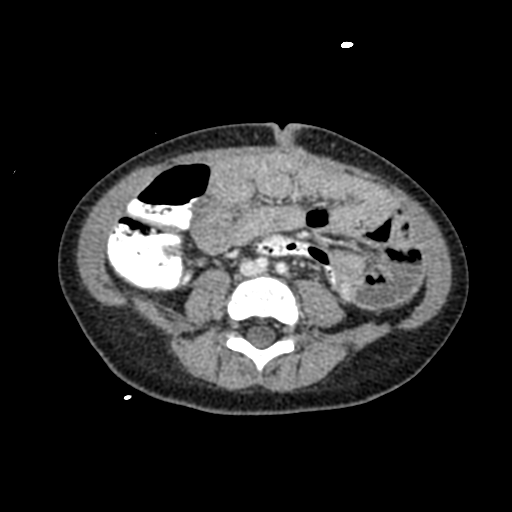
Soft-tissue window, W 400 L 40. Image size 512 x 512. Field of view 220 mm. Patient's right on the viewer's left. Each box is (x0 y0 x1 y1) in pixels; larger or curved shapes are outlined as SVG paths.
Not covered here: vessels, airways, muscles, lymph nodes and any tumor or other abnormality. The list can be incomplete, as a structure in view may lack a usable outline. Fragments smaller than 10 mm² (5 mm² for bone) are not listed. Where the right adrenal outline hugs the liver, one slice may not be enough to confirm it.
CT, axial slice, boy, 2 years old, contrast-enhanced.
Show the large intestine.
Outline M183 161H205L212 169L206 195L191 207L189 226L182 244L183 262L192 269V277L178 291L156 293L137 289L118 278L108 264L106 244L110 230L133 196L161 168Z; outline M274 233L299 238L328 250L331 256L337 291L333 292L330 289L322 266L311 259L291 255L266 257L258 255L251 250L250 246L258 238Z; about 20.1 cm² on this slice.
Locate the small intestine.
Outline M273 151L293 152L324 166L379 182L393 192L417 230L425 257L424 278L412 298L382 310H364L347 303L339 293L330 248H350L364 254L369 251L364 243L350 237L327 236L304 227L266 233L215 255L207 254L195 243L189 232L193 207L208 195L213 162Z; about 38.5 cm² on this slice.
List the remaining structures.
- Skeleton: outline M230 336L240 337L259 350H264L278 341L291 340L293 342V349L290 352H284L274 356L266 362L261 369H258L251 358L241 351L233 350L227 346L226 342Z; (228 277 298 324)
- Outer skin contour: outline M250 122L317 126L369 148L418 183L453 225L467 263L465 304L440 349L418 373L399 387L364 403L338 409L277 415L211 413L156 399L125 383L105 364L78 324L60 284L58 253L66 223L82 197L114 168L157 144L196 130Z